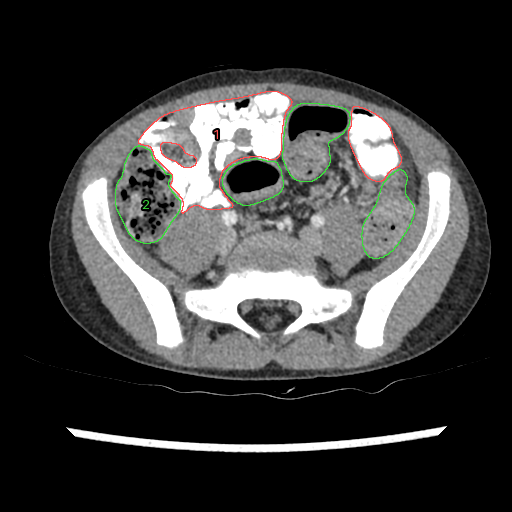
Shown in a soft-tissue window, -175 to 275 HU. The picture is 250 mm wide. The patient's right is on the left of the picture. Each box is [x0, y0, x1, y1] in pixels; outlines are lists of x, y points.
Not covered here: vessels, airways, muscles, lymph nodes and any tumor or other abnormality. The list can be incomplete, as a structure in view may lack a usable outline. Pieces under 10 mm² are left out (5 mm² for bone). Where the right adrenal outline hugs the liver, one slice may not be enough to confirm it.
Transverse CT slice, boy, 8 years old, contrast-enhanced.
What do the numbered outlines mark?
1: small intestine
2: large intestine
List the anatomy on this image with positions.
Large intestine at outline 138,145 149,149 153,159 171,175 168,185 180,200 180,209 162,237 150,243 137,241 128,233 115,205 116,184 122,175 124,163 130,151; [222, 158, 283, 205]; outline 300,103 339,106 345,108 350,116 349,124 344,132 328,143 329,165 319,177 312,181 294,179 282,159 286,118 292,108; outline 398,169 403,170 407,176 405,193 414,207 413,218 392,251 383,257 372,258 366,254 362,245 362,226 376,203 383,182. The small intestine is at outline 265,91 281,92 292,101 283,120 279,156 275,159 244,157 222,171 219,186 232,207 206,209 194,205 182,213 182,199 170,186 172,175 155,159 149,146 138,143 140,136 154,121 169,112 with a hole 163,142 178,144 196,159 195,164 184,167 166,157 160,149; outline 353,106 359,106 375,113 388,124 393,141 401,156 399,166 392,169 381,181 372,180 364,174 350,146 348,130 351,125. Bones at outline 102,177 106,180 111,224 120,245 136,264 163,284 170,295 182,337 182,341 176,346 168,347 157,342 153,320 140,293 90,229 82,193 88,184; outline 245,270 291,270 303,276 312,275 324,288 347,290 351,294 351,304 344,312 330,319 310,322 285,334 288,326 302,313 298,302 283,298 247,298 237,305 236,310 259,337 231,323 203,318 186,306 186,292 214,289 229,274; outline 432,171 442,172 450,179 449,213 444,231 394,302 384,325 383,343 372,348 362,347 355,339 356,326 366,295 377,282 401,266 418,246 426,228 429,208 427,176. The skin surface is at outline 280,67 319,70 380,92 414,112 452,146 481,194 489,227 489,272 475,307 455,332 423,355 392,367 345,377 294,382 214,380 149,367 106,348 66,312 50,274 52,217 73,165 110,124 169,86 215,70.